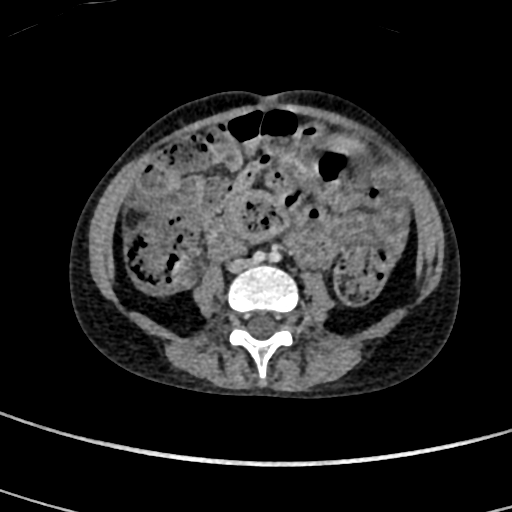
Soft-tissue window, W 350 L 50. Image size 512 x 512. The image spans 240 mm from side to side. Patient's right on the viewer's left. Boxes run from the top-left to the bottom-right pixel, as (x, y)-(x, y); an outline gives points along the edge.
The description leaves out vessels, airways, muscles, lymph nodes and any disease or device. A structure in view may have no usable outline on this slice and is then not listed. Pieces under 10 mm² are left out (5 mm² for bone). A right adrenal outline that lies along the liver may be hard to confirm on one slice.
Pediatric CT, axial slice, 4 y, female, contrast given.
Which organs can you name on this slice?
Small intestine and large intestine.
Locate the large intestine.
Outline (261, 107) (289, 109) (304, 122) (321, 120) (329, 129) (296, 155) (284, 156) (275, 151) (260, 150) (236, 170) (219, 161) (184, 175) (176, 186) (175, 194) (184, 202) (201, 232) (202, 255) (197, 277) (191, 286) (176, 293) (162, 297) (147, 296) (131, 280) (122, 247) (122, 207) (135, 176) (147, 160) (169, 142) (209, 124); outline (296, 183) (304, 186) (308, 195) (290, 213) (290, 225) (273, 236) (262, 241) (249, 243) (234, 233) (224, 222) (226, 207) (236, 195) (252, 188) (279, 194); outline (378, 244) (386, 245) (393, 258) (393, 265) (385, 283) (375, 298) (365, 305) (357, 307) (346, 305) (337, 297) (334, 290) (334, 263) (346, 250) (353, 246).
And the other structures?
- Small intestine: outline (330, 133) (347, 134) (372, 144) (387, 156) (397, 171) (409, 205) (406, 244) (398, 260) (387, 243) (358, 243) (346, 247) (328, 268) (300, 267) (282, 241) (282, 236) (292, 226) (292, 214) (308, 199) (310, 190) (302, 182) (295, 181) (274, 192) (265, 185) (266, 171) (263, 167) (253, 184) (231, 196) (222, 211) (224, 226) (246, 245) (247, 252) (219, 260) (209, 258) (202, 229) (187, 203) (178, 195) (181, 181) (192, 175) (222, 176) (234, 180) (246, 165) (264, 152) (283, 158) (296, 157)
- Bones: (229, 267)-(297, 311); outline (236, 329) (243, 330) (254, 339) (260, 341) (269, 339) (277, 332) (287, 331) (291, 336) (292, 342) (289, 345) (281, 344) (274, 350) (265, 365) (265, 376) (261, 377) (258, 365) (248, 349) (241, 344) (234, 345) (230, 341) (230, 335)
- Skin surface: outline (293, 90) (328, 92) (366, 108) (400, 137) (429, 174) (451, 219) (459, 252) (459, 300) (445, 343) (427, 365) (407, 379) (377, 393) (341, 399) (205, 393) (152, 381) (119, 366) (87, 337) (76, 317) (70, 295) (72, 239) (92, 191) (126, 148) (146, 128) (173, 109) (221, 92) (276, 94)